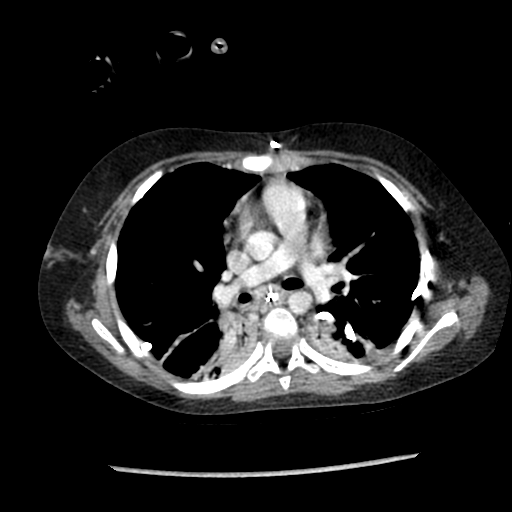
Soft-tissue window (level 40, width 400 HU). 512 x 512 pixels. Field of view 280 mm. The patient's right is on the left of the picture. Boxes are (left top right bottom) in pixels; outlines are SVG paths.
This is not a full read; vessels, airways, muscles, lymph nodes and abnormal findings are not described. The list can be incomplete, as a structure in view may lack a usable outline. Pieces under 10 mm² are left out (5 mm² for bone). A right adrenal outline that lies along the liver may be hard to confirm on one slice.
CT, axial slice, girl, 8 years old, IV and oral contrast given.
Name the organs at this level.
Spinal canal, right lung, left lung, heart and esophagus.
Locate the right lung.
Outline M201 162L252 174L258 179L236 198L221 222L225 266L211 289L205 320L190 331L179 333L158 357L152 343L132 328L118 302V240L130 211L161 178L183 166Z with a hole M192 257L203 265L205 271L202 274L191 265Z; outline M208 324L215 325L219 332V336L217 338L215 348L205 361L199 364L197 368L187 377L178 375L168 370L164 364L172 353L189 336Z.
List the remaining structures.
Spinal canal: (272 340 292 359)
Left lung: outline M327 164L344 166L379 183L411 223L419 261L417 281L410 298L411 311L397 335L382 347L355 331L348 320L338 335L336 319L328 308H323L332 300L346 296L350 292V283L363 275L353 273L347 265L366 244L363 241L338 259H333L331 256L338 245L334 242L324 201L289 177L291 172Z; (346 341 363 356)
Heart: outline M274 177H286L318 198L323 205L330 245L326 255L328 270L318 283L289 273L262 285L246 286L239 284L228 268L224 243L228 214L252 188Z
Esophagus: (259 287 286 307)
Bones: outline M94 319L99 321L110 333L122 348L121 352L118 351L96 331L92 325V321Z; (106 245 116 282); outline M118 321L125 324L136 337L141 355L136 356L126 343L121 334Z; outline M157 172H159L161 175L141 197L135 201H132L138 188L147 179Z; outline M258 342L264 349L268 344L270 345L271 355L278 367L276 372L266 370L254 381L250 380L246 374L237 383L208 394L187 393L176 386L177 383L186 384L201 382L206 378L208 380H216L223 375L228 374L237 369L248 359Z; (243 156 271 171); (264 308 296 335); (279 376 290 388); outline M302 338L312 349L326 357L345 363H356L366 366L369 369L358 374L344 375L327 371L319 365L317 366V371L314 373L302 365H297L290 369L288 367V364L292 356V349L296 344L300 342Z; outline M380 178H383L393 184L413 207L405 209L387 190L381 182Z; outline M451 311H453L456 315L457 320L452 324L444 326L434 332L421 349L399 370L396 371L395 368L411 354L425 335L433 328L443 315Z; (395 321 419 353); (420 251 434 284)
Skin surface: outline M320 122L375 126L415 145L458 189L510 260V298L493 348L481 363L451 381L383 403L200 416L169 411L118 389L82 366L57 344L44 324L38 301L42 258L68 200L101 158L135 136L163 128L268 132Z